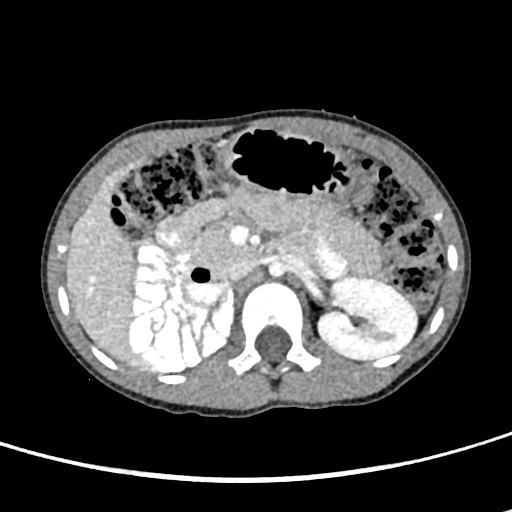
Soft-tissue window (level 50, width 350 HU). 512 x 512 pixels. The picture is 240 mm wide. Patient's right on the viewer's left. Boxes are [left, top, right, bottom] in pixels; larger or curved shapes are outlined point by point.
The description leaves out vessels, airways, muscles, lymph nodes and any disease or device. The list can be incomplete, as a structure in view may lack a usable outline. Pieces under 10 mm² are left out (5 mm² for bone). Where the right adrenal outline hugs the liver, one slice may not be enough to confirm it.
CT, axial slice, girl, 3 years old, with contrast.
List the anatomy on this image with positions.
The liver is at outline 142,157 145,157 143,163 129,169 113,183 108,216 112,225 128,240 132,251 129,345 136,354 150,361 155,366 153,369 122,362 104,352 91,339 74,313 66,279 69,246 77,219 109,174; 19.3 cm². Stomach at outline 251,127 299,134 339,148 355,165 353,193 341,199 295,197 233,179 222,165 222,153 240,131; 16.2 cm². The pancreas is at outline 209,230 224,230 229,241 232,244 239,247 250,246 254,248 257,257 255,259 242,259 234,265 227,266 205,253 194,254 192,251 195,243; 3.0 cm². The duodenum is at [182, 255, 227, 306]; 4.1 cm². The small intestine is at outline 239,185 290,198 347,201 345,213 379,244 392,282 359,274 345,275 333,281 324,279 298,253 284,248 274,229 248,223 214,221 202,228 191,247 181,277 180,292 189,304 197,308 213,308 222,300 229,281 234,302 231,337 221,350 197,365 176,372 156,373 156,364 130,344 135,283 133,249 154,243 156,227 166,218 215,198 228,198; 42.4 cm². Large intestine: outline 218,135 221,137 215,146 220,151 219,164 235,183 233,191 227,196 204,199 170,213 154,226 153,241 133,246 110,217 116,183 130,170 142,166 151,154; outline 351,149 367,152 392,168 416,193 440,231 445,248 445,274 436,301 426,316 421,315 412,302 395,288 379,241 346,211 358,182 358,167 348,151; 35.6 cm². The left kidney is at outline 348,277 366,277 382,282 411,304 417,321 411,339 403,348 383,357 357,360 338,353 324,342 318,332 318,320 323,314 341,312 353,327 364,326 369,322 364,316 346,312 330,294 335,282; 13.2 cm². Bones at [58, 287, 68, 314]; [92, 348, 116, 369]; [159, 375, 184, 384]; outline 270,283 285,286 295,295 301,309 302,347 320,361 306,371 299,364 289,360 287,354 292,347 290,335 276,322 267,323 254,340 254,348 260,359 238,374 228,362 240,355 245,348 246,335 242,323 244,304 256,288; [374, 355, 399, 367]; [430, 308, 443, 332]; [448, 245, 457, 269]. Skin surface at outline 289,108 336,112 377,126 414,150 442,182 462,217 470,250 467,297 448,341 405,384 386,397 364,405 279,409 246,419 228,420 162,411 108,387 70,353 54,329 44,303 40,276 42,247 48,224 62,194 101,147 136,126 168,119 229,117.